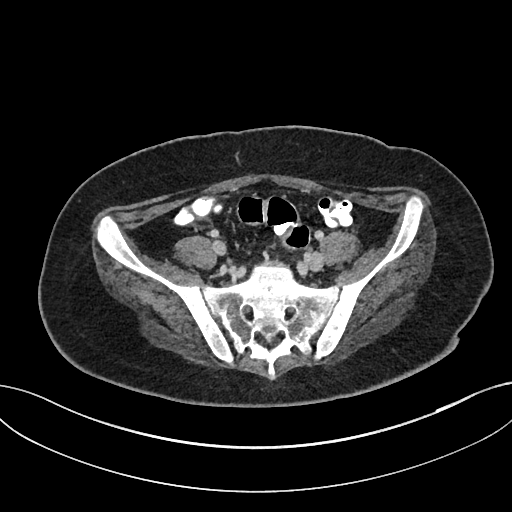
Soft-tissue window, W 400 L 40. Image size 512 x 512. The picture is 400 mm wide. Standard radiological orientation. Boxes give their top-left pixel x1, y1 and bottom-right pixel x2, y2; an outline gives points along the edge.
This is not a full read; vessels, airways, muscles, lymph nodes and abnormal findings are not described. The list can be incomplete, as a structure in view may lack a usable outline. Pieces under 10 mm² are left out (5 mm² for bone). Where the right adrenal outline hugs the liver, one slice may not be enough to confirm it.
Axial CT image, 15 y, male, with contrast.
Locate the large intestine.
Outline [243, 195, 264, 199, 272, 195, 278, 195, 288, 200, 296, 208, 301, 221, 310, 228, 309, 244, 301, 250, 289, 249, 281, 242, 271, 227, 267, 227, 264, 224, 246, 225, 240, 223, 236, 216, 236, 205, 239, 198]; x1=318 y1=196 x2=352 y2=227.
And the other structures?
Small intestine: outline [206, 195, 216, 197, 217, 201, 222, 204, 223, 208, 219, 214, 216, 215, 213, 212, 211, 212, 206, 216, 198, 216, 185, 225, 176, 225, 174, 223, 173, 219, 182, 207, 188, 206, 196, 199]
Skeleton: outline [107, 216, 117, 226, 132, 253, 147, 268, 173, 284, 186, 287, 197, 286, 199, 288, 201, 298, 227, 344, 232, 358, 231, 361, 218, 357, 212, 351, 185, 302, 175, 291, 159, 280, 118, 261, 102, 246, 98, 239, 98, 229, 102, 219]; outline [259, 266, 286, 268, 296, 283, 309, 288, 337, 288, 337, 298, 328, 314, 307, 340, 309, 349, 302, 351, 292, 345, 289, 353, 274, 360, 273, 374, 268, 371, 266, 359, 250, 356, 252, 351, 248, 345, 241, 352, 237, 349, 222, 316, 212, 311, 204, 295, 208, 287, 225, 288, 247, 281] with a hole [245, 303, 254, 309, 252, 322, 244, 320, 239, 314] with a hole [288, 305, 295, 306, 300, 312, 290, 323, 283, 320, 283, 310] with a hole [266, 326, 286, 333, 286, 338, 270, 352, 252, 339, 257, 329]; outline [413, 198, 417, 198, 421, 203, 421, 212, 416, 232, 409, 245, 398, 256, 384, 264, 368, 280, 356, 298, 338, 342, 329, 353, 317, 357, 318, 340, 340, 299, 343, 286, 364, 278, 389, 253, 402, 226, 406, 205]
Outer skin contour: outline [271, 126, 328, 128, 362, 134, 391, 146, 412, 148, 434, 158, 462, 182, 485, 223, 493, 257, 493, 273, 484, 297, 461, 331, 454, 348, 436, 363, 386, 387, 323, 403, 275, 408, 180, 403, 113, 385, 69, 362, 56, 348, 44, 326, 38, 287, 52, 229, 77, 188, 109, 164, 169, 140]